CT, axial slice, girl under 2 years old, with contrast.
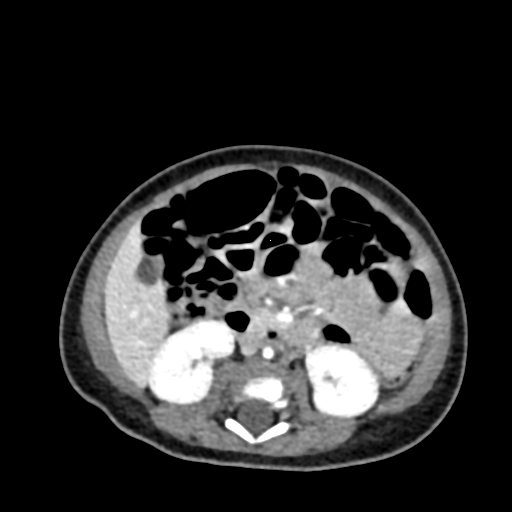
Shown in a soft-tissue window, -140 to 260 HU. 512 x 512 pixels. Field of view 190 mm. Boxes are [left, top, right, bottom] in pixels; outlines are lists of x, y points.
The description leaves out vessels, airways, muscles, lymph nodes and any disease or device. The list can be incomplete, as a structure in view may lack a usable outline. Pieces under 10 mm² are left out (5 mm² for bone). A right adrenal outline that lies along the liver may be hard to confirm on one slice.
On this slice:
| Structure | Location |
|---|---|
| Spinal canal | [238, 399, 273, 433] |
| Liver | outline 136,223 139,225 140,254 133,264 132,273 147,286 163,286 169,324 167,333 153,350 143,387 135,384 120,367 110,342 104,309 108,272 120,246; 8.4 cm² |
| Gallbladder | [134, 255, 162, 284] |
| Pancreas | [254, 307, 275, 319] |
| Duodenum | outline 236,301 247,303 253,313 265,321 289,323 304,318 315,318 319,322 319,334 314,343 303,352 285,351 275,347 250,343 239,344 234,333 221,316 222,309; 4.0 cm² |
| Small intestine | outline 300,197 324,198 337,217 368,225 384,250 401,262 406,273 401,300 406,310 420,322 422,333 413,358 396,374 380,381 370,362 355,348 336,342 315,345 321,333 324,312 318,304 303,303 291,307 267,295 261,304 253,307 245,298 233,268 203,241 206,236 229,232 256,220 274,228 284,228; 26.8 cm² |
| Large intestine | outline 283,165 312,172 357,192 393,221 411,242 431,288 433,329 423,360 400,387 384,390 382,384 413,362 424,334 422,321 404,303 403,291 408,276 404,264 384,248 368,223 344,219 333,211 325,197 307,198 299,190 284,226 268,225 256,218 227,231 204,233 202,243 232,270 240,296 225,303 219,317 197,319 169,332 171,321 164,268 156,256 142,251 142,216 169,196 183,193 220,174 258,166 276,172; 26.0 cm² |
| Right kidney | outline 207,319 219,320 228,328 235,342 232,353 213,361 213,381 202,400 191,404 173,404 160,398 149,386 154,353 171,334; 6.9 cm² |
| Left kidney | outline 323,344 350,348 370,366 377,380 379,393 375,403 364,413 342,418 316,408 305,357 311,349; 5.8 cm² |
| Bones | [225, 419, 288, 443]; outline 264,378 274,378 280,381 282,390 281,395 278,398 281,401 285,401 286,403 284,406 276,407 271,401 260,397 250,396 245,393 244,390 246,386 251,382 254,383 258,379 |
| Skin surface | outline 246,144 305,148 359,164 402,192 437,235 457,277 465,306 467,357 461,385 449,410 439,424 412,447 379,461 323,471 272,471 188,461 163,453 125,433 88,403 66,376 58,344 62,302 72,271 100,225 135,188 165,168 203,152 |